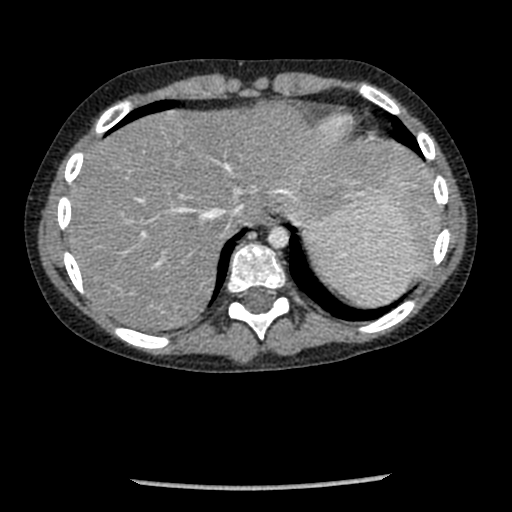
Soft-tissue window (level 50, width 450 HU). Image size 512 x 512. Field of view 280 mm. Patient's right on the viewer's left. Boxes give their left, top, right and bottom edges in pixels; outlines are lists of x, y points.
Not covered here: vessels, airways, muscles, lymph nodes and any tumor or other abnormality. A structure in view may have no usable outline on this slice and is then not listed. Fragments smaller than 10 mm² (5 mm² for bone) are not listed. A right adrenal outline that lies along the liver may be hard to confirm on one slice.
Axial CT, 9-year-old girl.
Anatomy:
| Organ or tissue | Where |
|---|---|
| Spinal canal | left=244, top=286, right=271, bottom=311 |
| Right lung | outline (162, 101) (168, 101) (171, 103) (171, 105) (166, 109) (152, 111) (150, 113) (140, 115) (125, 123) (121, 123) (131, 112) (144, 106) (147, 106) (149, 104); outline (229, 241) (232, 242) (233, 246) (227, 260) (227, 268) (225, 270) (225, 274) (222, 281) (218, 285) (218, 266) (220, 264) (222, 251) (227, 242) |
| Left lung | outline (293, 236) (299, 245) (307, 269) (317, 288) (313, 291) (314, 295) (320, 293) (325, 294) (338, 305) (350, 308) (352, 310) (359, 310) (362, 312) (378, 310) (380, 312) (376, 316) (366, 319) (346, 319) (334, 313) (328, 306) (327, 299) (323, 297) (318, 299) (314, 298) (308, 291) (303, 289) (296, 282) (290, 271) (290, 240); outline (393, 118) (396, 118) (415, 139) (417, 144) (417, 150) (399, 141) (394, 136) (394, 126) (392, 124) |
| Heart | left=312, top=111, right=379, bottom=151 |
| Esophagus | left=260, top=209, right=285, bottom=224 |
| Liver | outline (267, 103) (285, 103) (299, 109) (306, 116) (314, 137) (331, 150) (358, 153) (381, 141) (389, 141) (412, 153) (424, 165) (431, 180) (439, 223) (431, 254) (422, 272) (413, 280) (418, 251) (403, 205) (390, 192) (378, 189) (367, 191) (305, 224) (291, 220) (278, 205) (262, 208) (254, 223) (239, 227) (224, 240) (218, 252) (209, 299) (202, 311) (181, 327) (166, 331) (138, 329) (103, 311) (91, 297) (71, 247) (72, 196) (80, 169) (89, 154) (111, 134) (153, 114) (227, 111) |
| Spleen | outline (375, 191) (393, 196) (401, 205) (413, 235) (416, 260) (411, 279) (399, 296) (383, 305) (365, 307) (344, 296) (325, 279) (306, 247) (303, 230) (310, 223) |
| Skeleton | left=57, top=197, right=70, bottom=228; outline (66, 252) (73, 257) (77, 265) (82, 280) (82, 292) (76, 288) (68, 274) (64, 263) (64, 254); left=65, top=153, right=83, bottom=182; outline (125, 102) (129, 103) (129, 110) (112, 126) (102, 132) (97, 132) (96, 125) (101, 116) (110, 108); outline (118, 328) (130, 329) (149, 336) (164, 337) (167, 340) (167, 343) (159, 348) (146, 348) (137, 346) (121, 338) (116, 333) (116, 330); left=229, top=244, right=284, bottom=291; outline (281, 297) (287, 300) (288, 309) (284, 313) (276, 316) (269, 323) (265, 328) (263, 338) (261, 339) (256, 331) (246, 321) (231, 317) (229, 314) (230, 305) (234, 302) (237, 302) (242, 305) (251, 314) (264, 314) (267, 313) (273, 307) (274, 302); outline (363, 85) (369, 86) (389, 98) (397, 106) (399, 112) (393, 113) (366, 97) (360, 91); outline (405, 302) (412, 302) (413, 307) (409, 313) (397, 323) (375, 332) (366, 332) (360, 329) (364, 326) (367, 326) (377, 321); left=418, top=132, right=435, bottom=159; left=433, top=176, right=448, bottom=203; left=433, top=229, right=449, bottom=263 |
| Outer skin contour | outline (202, 58) (356, 60) (387, 72) (425, 102) (461, 154) (472, 183) (477, 213) (477, 237) (469, 275) (461, 293) (441, 318) (401, 342) (332, 363) (270, 371) (205, 373) (151, 365) (117, 355) (81, 338) (56, 316) (35, 279) (24, 234) (26, 201) (48, 148) (71, 113) (112, 78) (143, 66) |